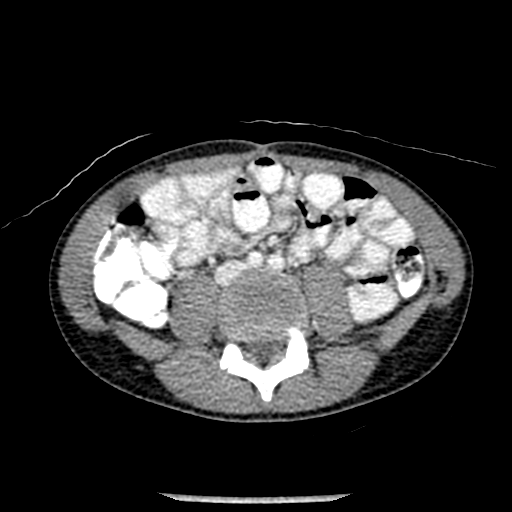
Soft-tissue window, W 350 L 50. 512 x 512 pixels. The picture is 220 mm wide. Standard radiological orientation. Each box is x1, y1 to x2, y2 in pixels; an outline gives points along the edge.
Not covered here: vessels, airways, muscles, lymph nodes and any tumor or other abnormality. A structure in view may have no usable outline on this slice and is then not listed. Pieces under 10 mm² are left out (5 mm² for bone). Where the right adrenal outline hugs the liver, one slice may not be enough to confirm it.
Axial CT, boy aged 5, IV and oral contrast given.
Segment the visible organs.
Large intestine: outline [130, 202, 140, 204, 146, 217, 137, 242, 143, 268, 152, 281, 163, 285, 167, 291, 167, 315, 163, 325, 158, 328, 135, 322, 102, 303, 94, 293, 94, 251, 111, 221]; x1=391 y1=243 x2=424 y2=299; about 13.5 cm² on this slice
Small intestine: outline [261, 153, 295, 168, 355, 174, 373, 183, 388, 198, 416, 235, 414, 241, 398, 243, 389, 252, 389, 270, 399, 296, 389, 311, 366, 324, 356, 324, 337, 268, 320, 257, 290, 269, 286, 260, 286, 243, 277, 233, 268, 235, 242, 255, 212, 253, 192, 267, 178, 267, 162, 281, 152, 278, 139, 250, 149, 220, 139, 198, 140, 193, 167, 174, 225, 166]; about 47.7 cm² on this slice
Skeleton: outline [290, 330, 298, 331, 301, 334, 306, 346, 308, 365, 300, 373, 279, 381, 273, 387, 271, 398, 268, 401, 262, 398, 260, 391, 252, 381, 246, 377, 230, 373, 227, 368, 222, 369, 220, 367, 220, 360, 224, 350, 227, 346, 234, 345, 239, 349, 243, 360, 259, 370, 268, 370, 286, 356, 288, 343, 292, 338]
Outer skin contour: outline [214, 139, 254, 142, 306, 140, 356, 152, 410, 179, 448, 214, 463, 234, 470, 251, 472, 288, 461, 329, 449, 351, 430, 372, 391, 395, 332, 415, 293, 422, 251, 424, 197, 417, 145, 401, 106, 383, 76, 357, 60, 332, 49, 296, 51, 258, 64, 227, 82, 203, 119, 172, 162, 152]